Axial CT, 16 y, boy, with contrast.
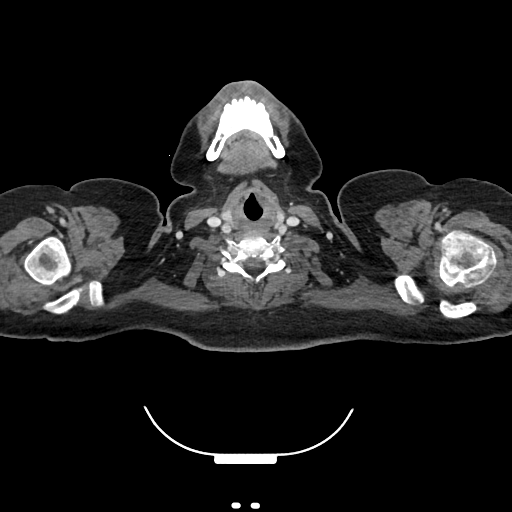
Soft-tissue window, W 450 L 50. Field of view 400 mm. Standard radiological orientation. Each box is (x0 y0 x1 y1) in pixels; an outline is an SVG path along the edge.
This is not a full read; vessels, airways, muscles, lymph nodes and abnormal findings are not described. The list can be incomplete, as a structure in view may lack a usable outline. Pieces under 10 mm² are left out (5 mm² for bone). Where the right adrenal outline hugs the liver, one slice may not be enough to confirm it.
Structures:
Spinal canal: (244 258 263 272). The bones are at (25 238 69 283); outline M74 290H76L79 293V296L76 302L68 309L58 313L50 311L46 307L47 304L60 299Z; (90 282 101 304); outline M245 97L263 104L269 115L273 133L283 147L284 154L281 157H276L259 134L248 129H242L232 134L224 142L219 155L215 159H208L206 153L216 135L224 106L234 99L238 100Z; outline M276 237L279 239V245L282 248L281 251L274 245L271 249L273 254L266 259L261 256L262 252L260 250L254 256L249 255L244 259L237 261V264L246 273L247 276H244L236 271H229L224 267L223 263L228 260L224 255V252H227L232 258H234L237 255V249L234 246L231 247L229 241L238 244L242 240L247 238H262L270 244Z; outline M279 260H282L284 262V265L281 269L269 272L258 278L269 264H275Z; (396 275 422 302); (440 232 495 285); (440 302 475 317). The skin surface is at outline M242 80L268 90L299 120L321 162L317 187L328 198H335L353 178L378 170H406L434 184L473 178L510 192L511 334L443 344L356 339L285 351H214L197 347L170 333L150 329L122 331L87 341L1 335V192L33 184L69 188L86 180L113 178L146 188L166 205L182 192L172 174V159L186 125L225 86Z.